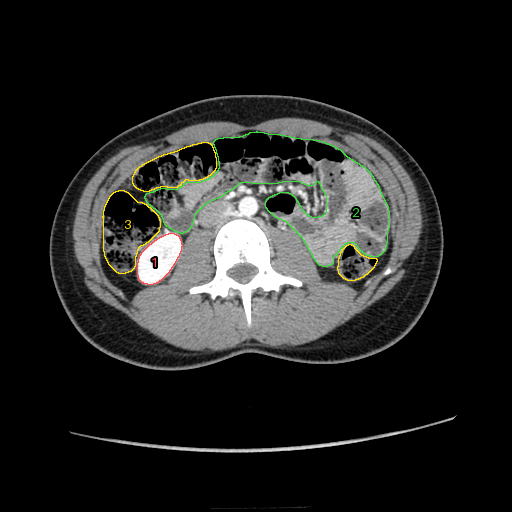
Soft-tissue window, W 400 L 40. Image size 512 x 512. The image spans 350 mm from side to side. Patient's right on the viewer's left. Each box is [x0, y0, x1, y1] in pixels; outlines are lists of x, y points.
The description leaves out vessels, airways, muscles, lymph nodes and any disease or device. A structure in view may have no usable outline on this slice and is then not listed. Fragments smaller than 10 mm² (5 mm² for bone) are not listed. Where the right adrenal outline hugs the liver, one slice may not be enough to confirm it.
Transverse CT slice, 15 y, female, contrast-enhanced.
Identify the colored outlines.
1: right kidney
2: small intestine
3: large intestine
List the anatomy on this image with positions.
| Organ or tissue | Where |
|---|---|
| Large intestine | outline 118,190 124,190 138,202 146,204 158,215 160,220 159,231 138,248 134,268 125,273 116,272 108,264 103,251 103,210 109,196; outline 201,142 210,143 216,157 216,168 207,177 199,180 186,179 177,187 161,186 149,191 140,190 133,185 132,176 142,164 163,154; outline 348,244 353,245 362,255 369,258 377,259 374,267 367,274 355,280 347,280 343,278 338,273 337,269 340,252; 32.8 cm² |
| Right kidney | outline 168,233 178,235 181,240 182,246 179,256 169,272 161,280 153,284 141,282 137,275 137,262 139,255 154,240; 7.5 cm² |
| Small intestine | outline 256,131 319,140 335,146 365,167 378,184 388,206 385,250 378,256 370,256 348,242 333,257 332,264 319,265 302,238 265,207 268,197 288,192 308,215 321,216 326,211 326,196 317,181 311,186 299,181 241,182 206,203 194,215 191,227 183,233 166,226 161,215 146,202 146,193 160,188 176,189 185,182 200,182 212,176 219,167 213,144 215,139; 71.5 cm² |
| Bones | outline 238,219 253,222 265,234 273,270 301,282 300,286 283,283 277,290 265,291 260,286 253,289 250,294 249,323 241,292 238,289 231,287 225,297 216,295 213,298 209,292 191,294 189,291 193,287 209,283 215,277 216,265 213,251 215,239 222,226 with a hole 245,261 258,268 258,272 248,283 238,283 226,275 227,269 238,262 |
| Skin surface | outline 240,94 295,96 356,114 401,145 427,178 441,218 441,266 422,314 410,330 389,347 340,363 305,363 261,353 242,353 190,369 151,369 99,350 70,320 52,277 50,235 60,201 78,171 108,141 141,122 199,100 |